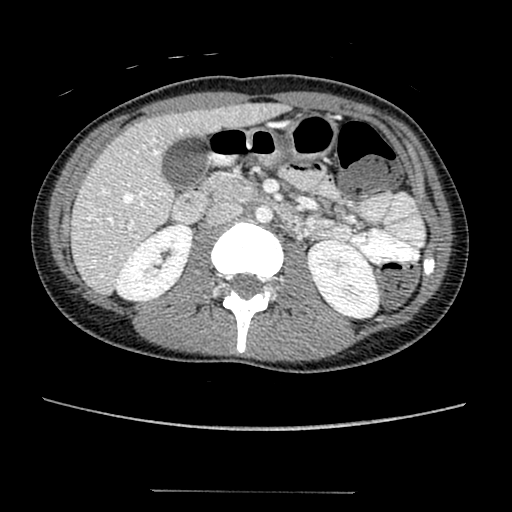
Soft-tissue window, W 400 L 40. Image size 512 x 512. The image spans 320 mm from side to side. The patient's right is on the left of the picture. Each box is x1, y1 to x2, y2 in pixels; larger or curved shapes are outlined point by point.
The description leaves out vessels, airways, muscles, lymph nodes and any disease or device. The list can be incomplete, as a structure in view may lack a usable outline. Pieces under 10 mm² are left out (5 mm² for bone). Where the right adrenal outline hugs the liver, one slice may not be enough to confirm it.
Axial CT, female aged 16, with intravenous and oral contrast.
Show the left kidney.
Outline [323, 240, 349, 244, 370, 266, 376, 280, 379, 301, 377, 309, 369, 317, 357, 319, 339, 312, 327, 302, 314, 283, 308, 266, 308, 251, 312, 245]; 16.0 cm².
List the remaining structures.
- Spinal canal: outline [240, 273, 253, 274, 260, 280, 260, 288, 254, 295, 250, 297, 243, 297, 235, 292, 233, 289, 231, 284, 232, 278]
- Liver: outline [246, 103, 275, 103, 289, 108, 255, 123, 189, 132, 169, 142, 161, 151, 157, 165, 159, 179, 172, 193, 166, 219, 127, 256, 109, 294, 103, 295, 88, 285, 72, 254, 71, 215, 80, 188, 103, 151, 122, 132, 144, 120]; 53.7 cm²
- Gallbladder: outline [192, 134, 201, 135, 205, 139, 209, 156, 207, 171, 197, 183, 190, 187, 182, 189, 170, 187, 164, 182, 160, 174, 162, 155, 172, 142, 183, 136]; 8.4 cm²
- Stomach: outline [308, 114, 326, 116, 333, 123, 334, 141, 331, 149, 325, 155, 300, 161, 286, 158, 272, 167, 260, 165, 253, 160, 249, 145, 252, 128, 262, 126, 281, 134, 296, 120]; 12.6 cm²
- Pancreas: outline [216, 174, 235, 174, 247, 179, 254, 187, 256, 196, 249, 202, 240, 201, 236, 199, 215, 199, 204, 184, 209, 177]; 4.5 cm²
- Duodenum: outline [188, 191, 200, 191, 204, 193, 208, 197, 209, 203, 204, 215, 199, 220, 190, 224, 183, 224, 174, 220, 171, 214, 176, 199, 181, 194]; outline [226, 128, 237, 128, 247, 132, 249, 158, 228, 166, 216, 166, 213, 164, 210, 157, 207, 139, 212, 133]; outline [273, 200, 284, 206, 296, 210, 303, 217, 304, 226, 300, 231, 293, 232, 285, 227, 280, 216, 269, 204]; 11.6 cm²
- Small intestine: outline [316, 160, 327, 164, 336, 190, 350, 200, 386, 191, 409, 194, 420, 210, 426, 229, 426, 239, 418, 258, 373, 263, 347, 241, 306, 237, 304, 227, 311, 215, 322, 215, 360, 231, 368, 227, 368, 223, 354, 213, 301, 191, 277, 175, 287, 162]; 28.0 cm²
- Large intestine: outline [349, 119, 361, 119, 370, 123, 397, 154, 403, 167, 403, 177, 396, 187, 358, 199, 350, 198, 338, 189, 335, 182, 338, 166, 336, 139, 340, 124]; outline [412, 262, 419, 262, 420, 264, 420, 274, 417, 283, 409, 296, 400, 306, 394, 309, 386, 309, 381, 299, 376, 268, 386, 263]; 22.5 cm²
- Right kidney: outline [175, 224, 186, 225, 192, 231, 187, 259, 177, 280, 153, 299, 133, 301, 121, 297, 116, 291, 116, 281, 129, 257, 150, 236]; 15.1 cm²
- Bones: outline [240, 222, 245, 222, 262, 230, 268, 237, 275, 239, 281, 249, 283, 255, 281, 266, 265, 280, 249, 272, 234, 273, 227, 277, 220, 273, 212, 262, 212, 250, 218, 239]; outline [232, 292, 234, 292, 244, 300, 250, 299, 257, 294, 263, 294, 265, 292, 269, 293, 267, 306, 264, 309, 256, 312, 250, 320, 245, 338, 245, 348, 242, 351, 240, 351, 237, 346, 238, 328, 234, 313, 224, 306, 224, 299]
- Skin surface: outline [270, 74, 316, 76, 361, 88, 401, 109, 427, 136, 455, 185, 469, 237, 463, 280, 444, 315, 418, 340, 388, 357, 358, 367, 322, 373, 288, 373, 242, 363, 161, 359, 116, 347, 79, 328, 48, 295, 32, 253, 31, 224, 36, 198, 61, 152, 93, 120, 156, 88, 203, 76]